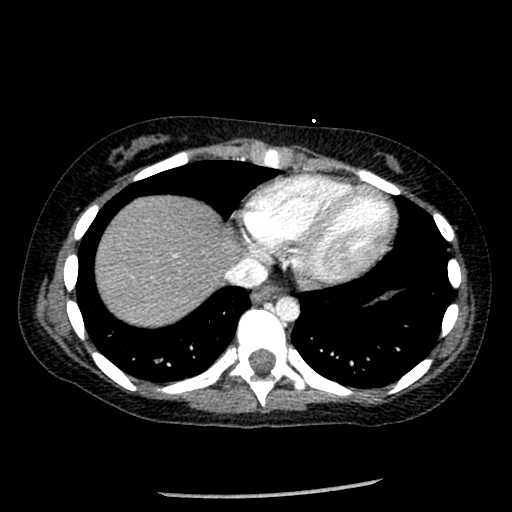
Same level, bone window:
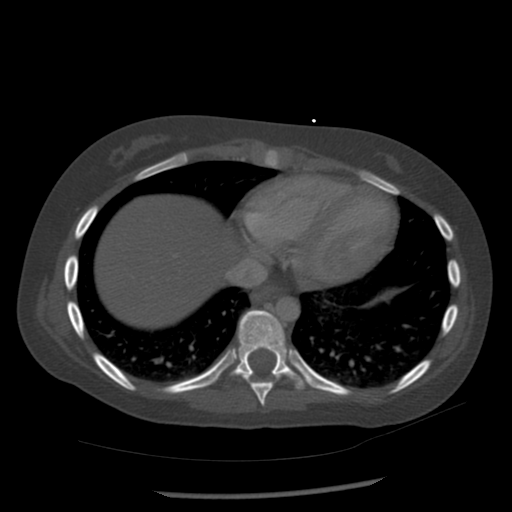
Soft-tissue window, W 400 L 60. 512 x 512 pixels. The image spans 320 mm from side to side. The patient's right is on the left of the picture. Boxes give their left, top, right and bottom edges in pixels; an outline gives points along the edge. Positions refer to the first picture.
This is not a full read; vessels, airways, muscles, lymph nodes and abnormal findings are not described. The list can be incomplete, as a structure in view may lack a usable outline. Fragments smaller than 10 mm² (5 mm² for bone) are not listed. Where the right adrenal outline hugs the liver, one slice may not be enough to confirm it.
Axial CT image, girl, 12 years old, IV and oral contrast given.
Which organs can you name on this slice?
Right lung, liver, right breast, heart, spinal canal, esophagus, left lung, spleen and left breast.
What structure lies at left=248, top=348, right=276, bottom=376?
Spinal canal.
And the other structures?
Right lung: outline (207, 161) (245, 162) (270, 168) (276, 173) (249, 189) (227, 215) (195, 195) (146, 193) (133, 197) (113, 214) (99, 236) (92, 267) (95, 291) (113, 318) (146, 332) (177, 325) (225, 288) (239, 288) (247, 295) (249, 305) (239, 313) (229, 342) (201, 371) (182, 371) (176, 376) (168, 373) (162, 379) (134, 375) (106, 356) (86, 327) (77, 290) (78, 253) (82, 239) (103, 207) (131, 184) (167, 170) with a hole (161, 355) (165, 361) (163, 364) (155, 364) (151, 360); 53.9 cm²
Liver: outline (145, 196) (177, 196) (205, 204) (233, 230) (243, 247) (242, 256) (223, 275) (223, 283) (179, 318) (156, 326) (134, 325) (116, 316) (102, 300) (95, 274) (98, 246) (107, 227) (124, 207); 55.9 cm²
Right breast: outline (160, 132) (166, 132) (170, 134) (173, 138) (172, 140) (163, 145) (147, 149) (126, 166) (120, 169) (112, 167) (106, 163) (102, 163) (102, 160) (113, 146) (137, 136); 4.9 cm²
Heart: outline (304, 172) (367, 184) (384, 192) (393, 202) (397, 223) (387, 248) (369, 269) (349, 281) (300, 289) (289, 265) (257, 242) (242, 223) (242, 208) (250, 195) (276, 178); 51.3 cm²
Esophagus: left=261, top=282, right=285, bottom=300; 1.3 cm²
Left lung: outline (400, 197) (431, 217) (445, 243) (449, 301) (435, 341) (421, 359) (395, 379) (361, 386) (353, 368) (351, 374) (347, 372) (344, 375) (317, 371) (292, 342) (292, 332) (302, 312) (301, 294) (319, 292) (323, 308) (335, 306) (326, 297) (328, 290) (362, 279) (394, 248) (400, 227) with a hole (404, 285) (409, 287) (388, 304) (382, 302) (369, 309) (357, 307) (386, 287) with a hole (332, 349) (340, 354) (338, 360) (329, 356); 61.6 cm²
Spleen: left=369, top=290, right=397, bottom=304
Left breast: outline (377, 150) (386, 150) (395, 155) (404, 166) (404, 172) (400, 174) (395, 174) (381, 158) (372, 154); 1.6 cm²
Bones: left=63, top=255, right=77, bottom=290; outline (69, 301) (72, 301) (77, 305) (81, 314) (84, 328) (83, 338) (81, 338) (76, 333) (68, 317) (66, 306); outline (94, 205) (98, 208) (95, 216) (83, 234) (76, 239) (74, 237) (74, 230) (79, 219) (89, 208); outline (95, 352) (103, 356) (120, 370) (135, 387) (135, 389) (131, 390) (125, 388) (103, 372) (94, 360) (93, 354); outline (183, 152) (187, 155) (187, 160) (184, 163) (164, 169) (140, 179) (134, 179) (137, 174) (147, 167) (157, 164); outline (252, 309) (266, 309) (272, 313) (282, 324) (285, 346) (295, 350) (317, 374) (350, 393) (333, 394) (312, 387) (306, 382) (302, 389) (298, 389) (295, 381) (284, 374) (276, 379) (271, 373) (276, 357) (262, 347) (248, 356) (248, 362) (253, 370) (251, 381) (274, 381) (263, 405) (245, 379) (231, 374) (240, 361) (237, 358) (215, 381) (204, 387) (180, 393) (162, 390) (202, 374) (229, 349) (237, 350) (240, 345) (239, 322); left=264, top=150, right=278, bottom=167; outline (360, 171) (368, 172) (392, 184) (399, 190) (399, 193) (393, 194) (384, 191) (363, 180) (358, 173); outline (424, 360) (430, 360) (430, 364) (426, 371) (420, 377) (400, 390) (390, 393) (390, 391) (397, 385) (403, 376); outline (435, 214) (440, 215) (450, 226) (453, 232) (453, 237) (450, 240) (446, 239) (438, 228) (434, 219); left=442, top=304, right=458, bottom=335; left=448, top=260, right=461, bottom=287
Skin surface: outline (166, 116) (215, 116) (362, 130) (413, 149) (446, 174) (477, 216) (491, 266) (491, 299) (485, 332) (473, 364) (456, 389) (432, 410) (389, 425) (209, 427) (162, 423) (130, 415) (48, 371) (26, 345) (17, 316) (22, 269) (38, 216) (63, 174) (94, 143) (130, 124)